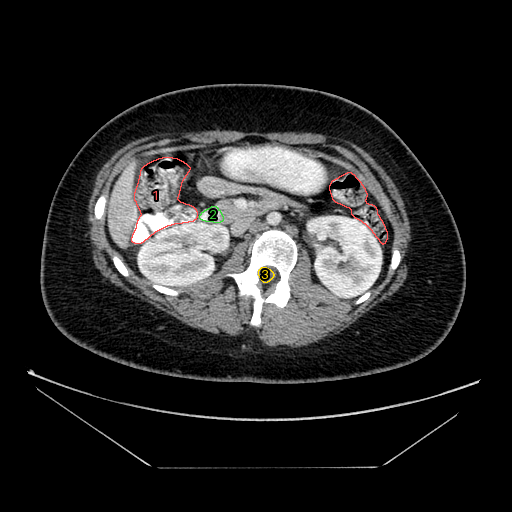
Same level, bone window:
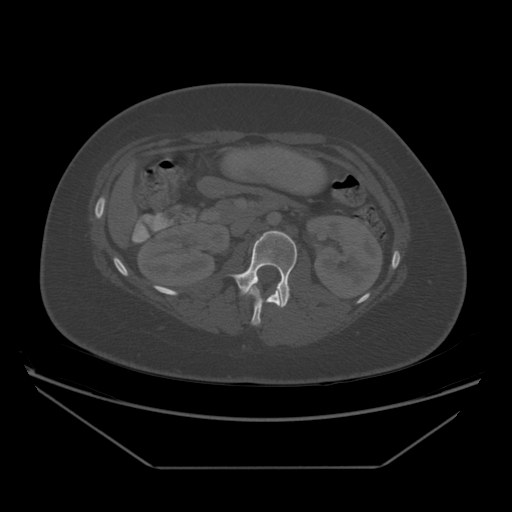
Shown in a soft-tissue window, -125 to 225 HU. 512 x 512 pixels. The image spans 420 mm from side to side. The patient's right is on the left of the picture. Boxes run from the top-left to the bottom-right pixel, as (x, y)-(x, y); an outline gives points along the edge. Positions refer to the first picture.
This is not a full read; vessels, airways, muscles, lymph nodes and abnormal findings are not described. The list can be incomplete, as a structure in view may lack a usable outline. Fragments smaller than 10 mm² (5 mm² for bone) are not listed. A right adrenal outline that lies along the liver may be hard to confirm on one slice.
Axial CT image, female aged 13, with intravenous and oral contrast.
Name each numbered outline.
1: large intestine
2: duodenum
3: spinal canal
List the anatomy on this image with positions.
Spinal canal: (258, 267)-(274, 282). The liver is at (107, 161)-(137, 248). Stomach at outline (266, 144) (278, 144) (319, 161) (327, 170) (327, 181) (323, 188) (311, 195) (299, 195) (268, 183) (234, 179) (220, 170) (222, 156) (227, 150) (240, 146). Pancreas at outline (224, 199) (229, 200) (239, 209) (251, 209) (259, 214) (251, 218) (236, 218) (229, 221) (225, 218) (224, 213) (217, 205) (217, 202) (219, 200). The duodenum is at (199, 206)-(223, 222). Small intestine: outline (204, 176) (213, 176) (238, 184) (262, 187) (291, 198) (305, 207) (285, 207) (270, 211) (263, 211) (258, 206) (260, 196) (250, 192) (237, 193) (222, 197) (207, 196) (203, 194) (197, 187) (197, 181). Large intestine at outline (162, 157) (177, 158) (190, 167) (181, 183) (177, 198) (193, 206) (197, 211) (197, 217) (193, 221) (168, 225) (143, 242) (134, 243) (131, 237) (141, 214) (134, 200) (140, 170) (147, 163); outline (347, 172) (354, 174) (365, 188) (367, 193) (366, 202) (376, 207) (377, 213) (387, 231) (387, 239) (385, 243) (382, 244) (364, 223) (355, 218) (348, 207) (337, 203) (332, 199) (329, 190) (331, 181). Right kidney: outline (196, 223) (218, 224) (227, 228) (229, 238) (227, 251) (203, 252) (212, 256) (214, 270) (205, 279) (184, 286) (162, 285) (149, 280) (138, 267) (137, 256) (140, 248) (163, 230). Left kidney: outline (325, 215) (341, 215) (357, 220) (368, 229) (380, 247) (382, 259) (375, 280) (364, 292) (353, 297) (342, 298) (335, 294) (322, 282) (314, 268) (314, 259) (319, 247) (329, 246) (340, 252) (342, 250) (335, 239) (316, 239) (308, 233) (307, 222). Skeleton at (94, 197)-(105, 218); outline (115, 257) (118, 258) (125, 266) (128, 271) (127, 275) (121, 273) (115, 266) (113, 260); (154, 285)-(177, 295); outline (269, 230) (277, 230) (287, 234) (296, 246) (297, 256) (289, 273) (289, 297) (283, 307) (266, 301) (267, 297) (276, 289) (281, 278) (278, 269) (272, 265) (264, 265) (258, 269) (258, 281) (255, 285) (263, 301) (260, 322) (254, 325) (251, 319) (256, 298) (251, 294) (243, 294) (231, 274) (244, 272) (249, 267) (254, 242); (357, 293)-(369, 303); (391, 250)-(400, 268). Outer skin contour: outline (245, 82) (320, 90) (362, 106) (399, 136) (437, 186) (461, 239) (465, 257) (465, 292) (457, 317) (445, 338) (418, 361) (368, 377) (309, 385) (210, 383) (165, 377) (119, 365) (76, 344) (53, 323) (40, 287) (42, 242) (52, 199) (78, 151) (106, 122) (139, 102) (183, 88).